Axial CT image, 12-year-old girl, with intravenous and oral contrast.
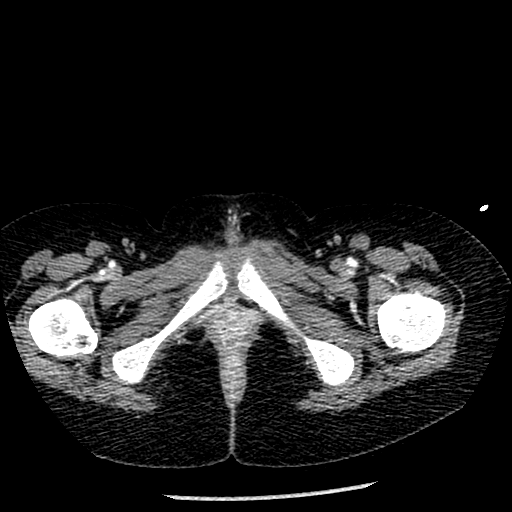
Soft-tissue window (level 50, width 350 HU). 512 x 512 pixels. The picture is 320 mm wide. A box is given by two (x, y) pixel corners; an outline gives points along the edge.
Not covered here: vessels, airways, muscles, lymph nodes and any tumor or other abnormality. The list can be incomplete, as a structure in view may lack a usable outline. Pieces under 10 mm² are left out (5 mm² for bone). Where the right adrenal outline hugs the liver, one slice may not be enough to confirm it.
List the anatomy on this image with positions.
[{"structure": "right proximal femur", "location": ["outline (63, 299) (74, 302) (81, 309) (95, 336) (96, 341) (93, 349) (84, 352) (53, 354) (42, 349) (34, 340) (29, 327) (30, 316) (41, 306)"], "area": "about 11.1 cm² on this slice"},
{"structure": "left proximal femur", "location": ["outline (400, 294) (422, 296) (441, 304) (444, 314) (443, 327) (437, 339) (430, 346) (414, 350) (395, 350) (389, 347) (382, 337) (378, 321) (378, 309) (384, 302)"], "area": "about 12.2 cm² on this slice"},
{"structure": "other bones", "location": ["outline (218, 262) (225, 274) (224, 279) (227, 282) (225, 289) (183, 321) (159, 343) (139, 380) (130, 382) (122, 379) (113, 368) (112, 358) (114, 355) (121, 350) (153, 337) (167, 326) (207, 279)", "outline (246, 262) (248, 262) (253, 267) (259, 278) (277, 300) (282, 312) (285, 314) (287, 318) (285, 321) (270, 313) (240, 290) (238, 286) (238, 274)", "outline (306, 338) (327, 342) (347, 352) (354, 362) (350, 375) (338, 384) (333, 385) (326, 382) (323, 379) (322, 374) (318, 369) (317, 364) (308, 348) (305, 339)"]},
{"structure": "outer skin contour", "location": ["outline (245, 192) (278, 194) (310, 212) (374, 202) (419, 206) (441, 214) (467, 230) (495, 257) (510, 277) (510, 297) (487, 363) (457, 410) (381, 449) (309, 467) (253, 467) (235, 461) (190, 469) (133, 467) (102, 458) (69, 430) (36, 386) (16, 345) (1, 297) (1, 228) (34, 210) (73, 202) (121, 204) (149, 220) (158, 221) (178, 202) (192, 196)"]}]